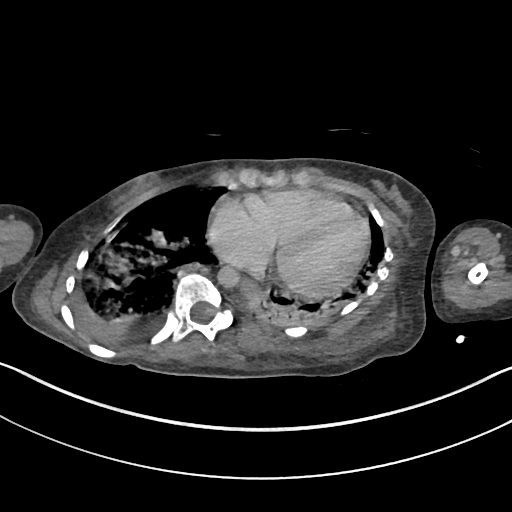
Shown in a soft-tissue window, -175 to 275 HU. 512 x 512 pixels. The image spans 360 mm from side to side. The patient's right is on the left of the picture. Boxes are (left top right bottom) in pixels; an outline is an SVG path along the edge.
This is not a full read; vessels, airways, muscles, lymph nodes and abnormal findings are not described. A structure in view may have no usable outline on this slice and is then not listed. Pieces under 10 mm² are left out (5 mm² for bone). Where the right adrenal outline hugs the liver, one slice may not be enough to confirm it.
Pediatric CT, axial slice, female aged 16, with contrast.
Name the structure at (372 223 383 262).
Left lung.
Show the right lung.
Outline M215 188H222L224 191L208 207L203 234V244L213 256V261L204 263L197 259L192 263L169 265L170 258L166 254L167 251L177 252L192 248L195 244L187 235L179 239H171L163 229L155 227H151L147 233L139 232L140 239L136 242L128 238L116 239L120 231L131 222L143 219L154 204L175 195L198 194Z; outline M163 274L171 275L169 281L170 285L163 295L162 303L157 308L151 310H144L142 308L136 309L131 305L126 304L125 301L131 300L138 289L147 281L158 278Z; 22.9 cm².
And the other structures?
- Spinal canal: (191 301 215 323)
- Heart: outline M262 188L324 190L349 196L359 203L369 227V248L359 272L343 292L328 298L304 297L261 281L218 259L206 237L207 220L214 203L231 191Z; 71.2 cm²
- Esophagus: (239 276 261 299); 2.0 cm²
- Right breast: outline M153 172L157 173L161 180L157 185L113 209H111L108 206L107 201L109 194L112 190L135 178Z; 4.6 cm²
- Left breast: outline M371 179L382 182L388 189L395 183L400 194L411 206L412 213L408 217H405L399 213L388 200L380 195L377 188L370 181Z; 3.2 cm²
- Bones: (61 306 73 328); (66 276 74 292); (76 251 87 268); outline M91 344L101 346L112 351L114 354L109 357L96 355L90 350L89 347Z; outline M192 274L202 276L211 282L219 293L220 301L219 305L215 306L201 298L189 308V318L198 324L207 325L217 313H223L228 310L232 316L231 323L227 327L217 330L211 340L198 329H192L179 339L174 340V333L172 332L161 341L152 343L153 337L165 325L170 312L178 322L180 321L175 311L176 292L181 279Z; (286 327 306 336); (342 302 357 314); (367 282 377 294); (372 209 383 225); (378 268 387 279); (385 248 392 260); (468 263 488 284)
- Skin surface: outline M222 158L344 160L393 172L414 185L429 202L434 218V237L424 269L423 299L427 318L417 342L398 355L329 377L164 375L88 359L30 327L16 311L11 297L0 290L1 204L25 208L45 228L51 229L140 174Z; outline M480 219L494 220L511 227V318L466 323L446 321L437 315L430 299L437 250L452 229L464 222Z